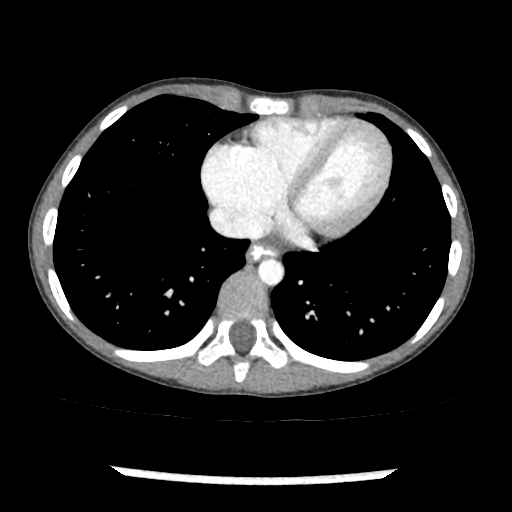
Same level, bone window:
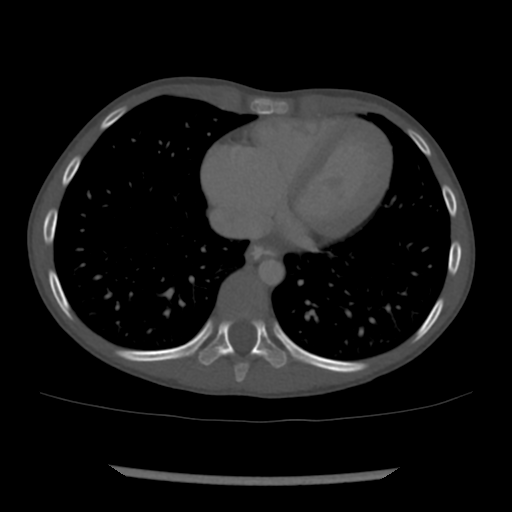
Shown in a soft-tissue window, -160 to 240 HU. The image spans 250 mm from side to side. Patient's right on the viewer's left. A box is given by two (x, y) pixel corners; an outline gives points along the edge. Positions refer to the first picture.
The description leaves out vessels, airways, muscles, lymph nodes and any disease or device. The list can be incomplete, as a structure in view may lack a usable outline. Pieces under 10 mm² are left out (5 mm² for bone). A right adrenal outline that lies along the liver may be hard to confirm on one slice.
Axial CT, 6-year-old male, contrast-enhanced.
Anatomy:
Spinal canal: (228, 321)-(256, 350). The right lung is at outline (158, 96) (200, 100) (226, 112) (254, 116) (217, 138) (207, 148) (199, 164) (199, 185) (205, 199) (205, 217) (209, 227) (218, 236) (231, 242) (244, 240) (247, 246) (243, 252) (243, 264) (224, 277) (211, 312) (190, 339) (172, 347) (137, 349) (109, 341) (91, 329) (72, 308) (54, 264) (54, 237) (64, 193) (84, 157) (101, 135) (127, 112) with a hole (172, 286) (175, 291) (170, 300) (158, 295). Heart: outline (304, 115) (350, 117) (374, 126) (384, 135) (390, 147) (391, 161) (382, 196) (349, 231) (311, 248) (280, 247) (233, 230) (220, 218) (204, 192) (201, 170) (207, 153) (217, 141) (248, 124). Esophagus at (246, 243)-(279, 262). Bones: (43, 208)-(57, 244); outline (50, 270) (52, 270) (57, 277) (68, 304) (68, 310) (72, 319) (70, 319) (64, 313) (52, 293) (48, 279) (48, 272); (62, 156)-(80, 185); (100, 106)-(125, 129); outline (209, 320) (211, 320) (212, 322) (211, 333) (191, 355) (168, 360) (138, 362) (126, 359) (116, 353) (117, 350) (155, 351) (182, 346) (192, 340) (203, 329); outline (225, 320) (232, 322) (228, 329) (228, 338) (234, 352) (232, 354) (221, 355) (208, 365) (205, 365) (199, 361) (199, 353) (215, 339) (218, 333) (218, 326); (234, 363)-(248, 381); outline (253, 320) (261, 320) (265, 324) (267, 336) (270, 341) (277, 348) (285, 352) (286, 362) (282, 366) (277, 368) (274, 367) (262, 356) (255, 354) (252, 355) (250, 353) (257, 339) (256, 328) (252, 323); (251, 98)-(287, 114); outline (275, 322) (282, 332) (294, 344) (306, 352) (330, 360) (358, 363) (361, 362) (367, 365) (363, 369) (354, 372) (334, 372) (295, 359) (274, 333) (273, 326); (408, 129)-(430, 155); outline (441, 298) (443, 299) (443, 306) (437, 319) (419, 339) (413, 341) (433, 307); (442, 184)-(457, 216); (448, 241)-(462, 275). Skin surface: outline (180, 78) (223, 80) (272, 92) (310, 89) (361, 92) (394, 106) (428, 135) (445, 159) (463, 197) (473, 238) (473, 269) (460, 307) (427, 346) (400, 365) (356, 385) (304, 396) (259, 397) (201, 393) (144, 379) (100, 358) (62, 326) (38, 289) (29, 257) (29, 221) (38, 195) (64, 152) (101, 112) (136, 90).